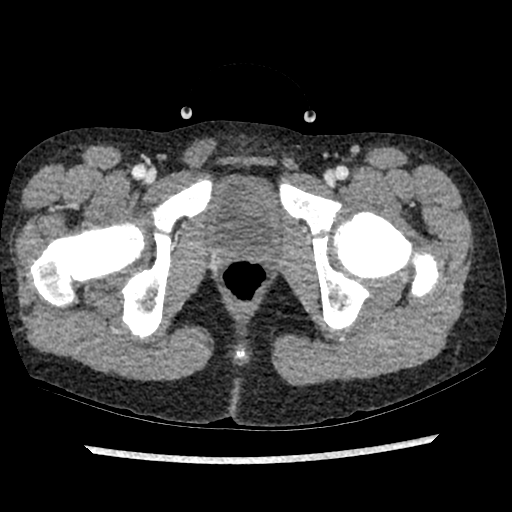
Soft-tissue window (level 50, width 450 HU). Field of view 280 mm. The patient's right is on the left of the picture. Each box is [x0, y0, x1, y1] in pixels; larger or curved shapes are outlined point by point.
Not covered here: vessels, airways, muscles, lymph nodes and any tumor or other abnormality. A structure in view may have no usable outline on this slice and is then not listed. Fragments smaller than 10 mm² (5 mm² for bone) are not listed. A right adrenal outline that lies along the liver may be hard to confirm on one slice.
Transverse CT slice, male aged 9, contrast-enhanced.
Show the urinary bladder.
Outline 228,173 257,175 274,185 279,203 281,237 278,248 272,254 233,256 214,251 206,245 203,228 208,203 217,179.
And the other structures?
Right proximal femur: outline 122,222 137,226 143,238 143,249 134,261 98,277 72,280 70,284 74,299 65,305 54,305 40,295 30,268 49,243 64,235 77,235
Rectum: [219, 259, 269, 310]
Left proximal femur: outline 355,212 369,212 382,217 416,248 435,257 437,279 430,289 420,296 411,292 410,287 417,272 412,264 405,264 380,277 356,275 341,264 333,249 334,236 342,221
Other bones: outline 201,180 211,183 210,198 206,206 191,217 178,217 166,233 172,248 161,321 149,335 135,335 122,319 122,290 135,274 150,269 156,260 154,234 166,233 155,225 153,212 171,196; outline 284,183 305,192 337,202 341,205 336,212 329,230 321,230 318,233 313,234 305,219 301,217 296,218 285,209 280,197 280,186; outline 325,236 328,237 326,255 330,267 347,278 358,281 369,293 355,319 348,326 340,329 330,327 323,319 321,291 315,267 316,263 313,257 312,240
Skin surface: outline 213,120 270,124 312,134 405,134 433,142 456,158 485,201 503,271 505,309 488,354 467,371 399,403 340,419 291,427 251,427 227,421 199,424 166,421 90,401 35,377 20,354 1,298 1,212 20,161 39,143 69,130 114,127 164,131 192,122